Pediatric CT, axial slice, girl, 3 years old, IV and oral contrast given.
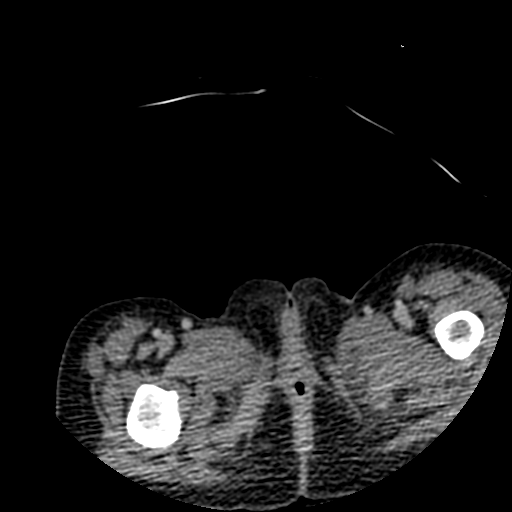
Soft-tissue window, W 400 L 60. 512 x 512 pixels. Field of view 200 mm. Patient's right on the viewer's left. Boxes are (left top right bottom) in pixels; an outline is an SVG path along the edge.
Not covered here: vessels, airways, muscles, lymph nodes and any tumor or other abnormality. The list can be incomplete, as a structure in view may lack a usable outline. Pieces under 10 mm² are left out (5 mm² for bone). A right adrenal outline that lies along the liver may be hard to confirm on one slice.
Structures:
- Rectum: (289 372 310 409)
- Right proximal femur: outline M144 384L175 391L178 395L179 434L172 443L164 447H146L134 440L127 429L126 421L134 395L136 390Z
- Left proximal femur: (434 311 483 359)
- Skin surface: outline M436 242L469 246L510 266L506 305L510 311L503 320L479 380L453 418L408 461L364 487L323 501H316L309 493H298L285 507L277 510L198 508L147 487L103 461L65 425L58 412L56 378L64 347L78 322L99 306L126 298L151 296L194 312H212L237 288L252 280L310 279L350 290L407 250Z